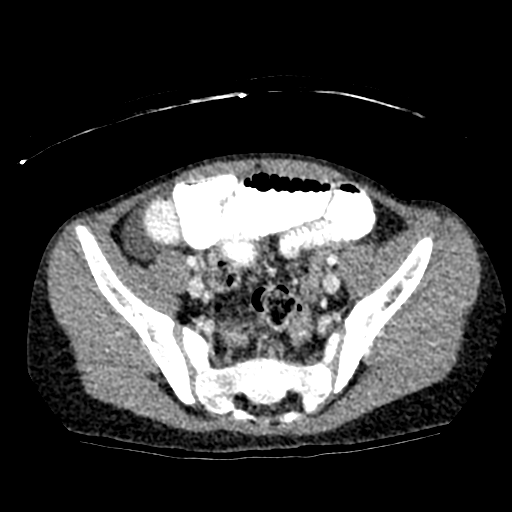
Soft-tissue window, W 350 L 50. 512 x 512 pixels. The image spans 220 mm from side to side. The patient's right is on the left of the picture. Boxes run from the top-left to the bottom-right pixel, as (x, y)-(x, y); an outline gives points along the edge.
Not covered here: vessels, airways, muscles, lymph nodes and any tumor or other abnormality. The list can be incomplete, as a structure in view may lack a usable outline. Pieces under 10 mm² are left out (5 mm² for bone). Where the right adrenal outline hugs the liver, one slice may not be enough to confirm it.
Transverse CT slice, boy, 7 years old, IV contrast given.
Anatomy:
[{"structure": "small intestine", "location": ["outline (256, 171) (356, 182) (366, 191) (373, 205) (373, 226) (362, 237) (339, 239) (308, 251) (295, 260) (288, 260) (282, 255) (280, 236) (275, 232) (269, 233) (261, 239) (261, 263) (253, 269) (244, 269) (231, 262) (214, 247) (179, 249) (160, 244) (147, 234) (144, 212) (149, 203) (166, 189) (185, 181) (231, 174) (244, 176)"]},
{"structure": "large intestine", "location": ["(206, 250)-(242, 292)", "outline (219, 299) (223, 300) (226, 303) (226, 312) (230, 316) (249, 322) (253, 326) (253, 334) (251, 340) (248, 345) (243, 349) (229, 349) (221, 345) (220, 343) (219, 323) (212, 310) (214, 303) (216, 300)", "outline (345, 240) (351, 240) (353, 244) (334, 251) (323, 265) (321, 292) (315, 307) (312, 334) (307, 345) (294, 347) (288, 332) (269, 329) (256, 319) (250, 299) (253, 288) (276, 283) (288, 286) (300, 284) (310, 256) (314, 252)"]},
{"structure": "bones", "location": ["outline (78, 226) (85, 227) (93, 236) (121, 283) (143, 303) (165, 314) (174, 323) (172, 335) (185, 360) (194, 399) (192, 403) (185, 403) (178, 397) (139, 334) (99, 289) (76, 232)", "outline (185, 327) (207, 344) (206, 358) (213, 370) (234, 368) (238, 364) (262, 359) (300, 368) (324, 364) (329, 340) (333, 334) (338, 334) (335, 353) (325, 365) (331, 373) (331, 389) (310, 411) (306, 410) (302, 392) (292, 387) (277, 400) (269, 402) (256, 401) (243, 391) (234, 392) (229, 398) (234, 409) (252, 417) (236, 418) (233, 410) (222, 413) (212, 411) (199, 399) (195, 390) (198, 372) (183, 347) (182, 330)", "(280, 412)-(295, 422)", "outline (425, 237) (430, 238) (432, 247) (419, 283) (383, 324) (344, 386) (334, 392) (339, 356) (346, 334) (345, 320) (359, 301) (373, 293) (397, 271) (417, 243)"]},
{"structure": "skin surface", "location": ["outline (238, 153) (290, 153) (332, 162) (401, 196) (447, 207) (477, 236) (497, 274) (505, 308) (482, 373) (448, 420) (424, 431) (353, 445) (197, 453) (85, 435) (70, 428) (52, 409) (30, 373) (26, 334) (34, 278) (54, 233) (78, 212) (160, 175) (199, 160)"]}]